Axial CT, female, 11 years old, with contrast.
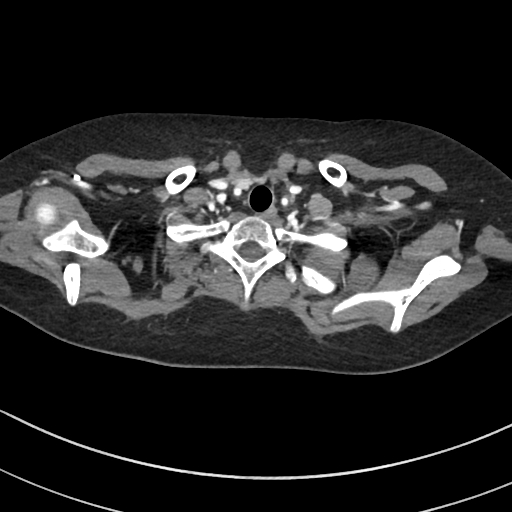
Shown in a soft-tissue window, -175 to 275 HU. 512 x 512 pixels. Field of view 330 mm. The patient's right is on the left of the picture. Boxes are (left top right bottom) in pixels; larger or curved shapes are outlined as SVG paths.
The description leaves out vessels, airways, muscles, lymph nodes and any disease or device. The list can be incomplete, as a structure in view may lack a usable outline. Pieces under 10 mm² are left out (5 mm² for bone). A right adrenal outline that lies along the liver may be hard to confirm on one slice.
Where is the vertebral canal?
At (240 242 261 261).
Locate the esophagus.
At (256 206 277 217).
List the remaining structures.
- Bone: (38 205 53 222); outline M74 220L83 231L88 234L100 237L107 244V248L103 253L90 258L69 250L53 251L44 245L43 241L45 238L62 230Z; (63 263 80 303); (165 165 195 193); outline M222 220L228 222L226 231L223 230L218 233L196 237L190 240L177 242L172 239L167 233V229L169 226H178L181 224L208 226L211 224H216Z; outline M251 216H259L268 222L271 234L275 240V246L285 256L282 260L268 268L255 281L246 297L245 286L241 276L232 265L209 249L202 251L201 247L204 243L211 245L221 243L234 225Z with a hole M248 239L258 242L268 252L254 262H247L236 253L234 247Z; outline M277 228H281L288 232H295L305 236H314L321 233H330L336 237L343 239L346 242V245L339 251H334L329 248H325L304 240L288 239L286 241H282L276 235Z; (286 265 295 281); outline M303 267L311 268L327 278L333 284V288L330 291L324 293L308 285L304 279Z; (319 159 346 186); outline M444 255L456 262L460 266L459 270L448 276H440L427 284L407 305L397 330L391 329L395 307L387 301H362L338 311H334L336 306L356 294L397 291L411 287L423 267L430 260Z
- Body surface (skin): outline M128 112L322 120L386 119L416 124L456 140L511 179L510 318L421 365L388 373L350 375L306 369H215L161 365L67 343L1 309V156L74 124Z